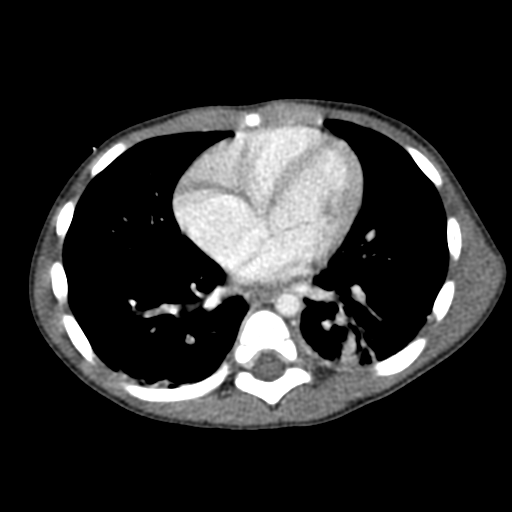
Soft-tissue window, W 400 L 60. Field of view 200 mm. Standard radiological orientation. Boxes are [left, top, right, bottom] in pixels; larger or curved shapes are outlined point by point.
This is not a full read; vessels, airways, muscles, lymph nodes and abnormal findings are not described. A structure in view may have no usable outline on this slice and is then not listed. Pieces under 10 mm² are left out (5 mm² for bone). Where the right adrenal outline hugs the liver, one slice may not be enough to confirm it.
Axial CT image, male under 2 years old, with intravenous and oral contrast.
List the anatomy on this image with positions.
| Organ or tissue | Where |
|---|---|
| Right lung | outline 191,132 227,134 200,151 183,170 171,193 171,212 179,233 221,269 223,280 208,291 201,291 191,281 189,290 196,298 193,301 182,298 177,303 163,301 153,307 139,309 138,301 128,297 129,310 134,316 144,319 164,314 181,319 199,308 208,314 226,300 236,297 243,300 247,309 231,346 208,375 181,382 169,377 149,381 119,366 113,369 94,350 68,299 64,242 78,202 88,185 118,157 145,140 |
| Heart | outline 278,126 307,126 344,141 361,170 361,200 343,238 323,264 293,279 265,285 242,284 232,279 181,229 174,214 173,195 184,173 212,146 224,139 232,139 238,130 244,132 |
| Spinal canal | [253, 350, 284, 381] |
| Esophagus | [258, 286, 277, 302] |
| Left lung | [300, 300, 344, 358]; outline 332,120 368,128 399,145 432,183 445,213 448,253 445,278 415,335 382,359 366,340 365,329 346,312 340,296 314,282 342,247 362,207 364,193 360,160 351,146 327,127 326,123 with a hole 354,283 366,294 364,304 350,295 349,287 |
| Skeleton | [50, 263, 66, 299]; [56, 202, 73, 236]; [62, 315, 92, 361]; [92, 143, 125, 174]; outline 224,365 227,366 227,373 221,382 204,394 194,398 176,401 150,401 133,395 125,388 126,385 157,389 179,388 184,385 196,384 209,378 220,370; [235, 310, 296, 364]; outline 289,368 299,368 306,372 310,378 308,381 292,387 272,404 256,395 240,389 235,383 236,378 241,372 247,372 258,380 272,382 281,377; [245, 114, 259, 125]; outline 418,339 423,339 425,341 424,345 419,354 409,365 393,374 378,374 375,368 375,366 378,363 395,355; outline 408,148 412,148 418,151 432,164 439,174 441,180 441,182 438,185 420,168; [433, 282, 454, 319]; [447, 218, 461, 258] |
| Outer skin contour | outline 285,98 318,99 368,109 404,125 421,137 453,174 507,262 510,270 507,285 487,319 455,352 393,393 330,421 275,429 217,429 159,421 118,405 66,366 47,343 34,319 29,298 29,273 38,238 52,207 89,158 122,132 187,109 |